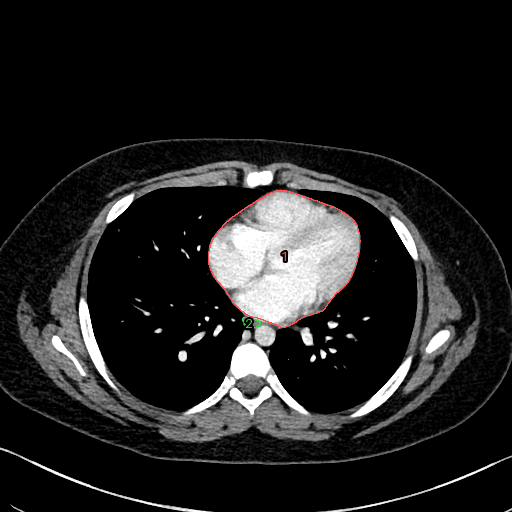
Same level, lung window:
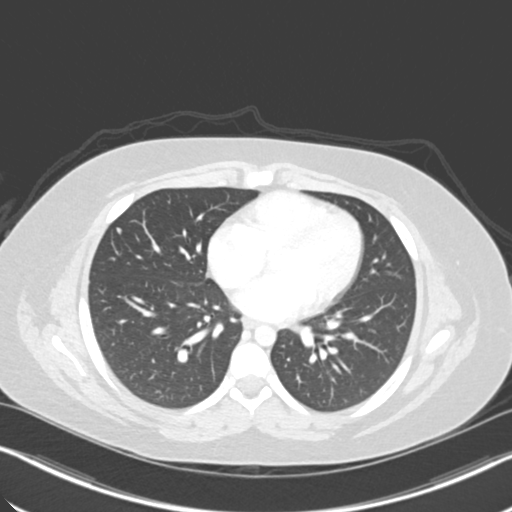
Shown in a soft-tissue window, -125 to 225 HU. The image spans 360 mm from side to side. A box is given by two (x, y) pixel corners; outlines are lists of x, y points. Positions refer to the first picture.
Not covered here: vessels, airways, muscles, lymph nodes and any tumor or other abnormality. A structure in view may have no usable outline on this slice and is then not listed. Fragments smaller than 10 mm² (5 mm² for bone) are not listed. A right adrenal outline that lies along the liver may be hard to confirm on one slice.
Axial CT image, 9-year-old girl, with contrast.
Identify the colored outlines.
1: heart
2: esophagus
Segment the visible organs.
The right lung is at outline (218, 186) (259, 192) (227, 217) (207, 244) (205, 276) (223, 291) (240, 314) (241, 336) (231, 352) (221, 382) (212, 393) (188, 407) (161, 407) (135, 395) (106, 362) (94, 334) (88, 304) (90, 265) (106, 229) (139, 198) (161, 188) with a hole (152, 240) (160, 249) (158, 252) (151, 245) with a hole (181, 247) (188, 253) (189, 259) (179, 250) with a hole (129, 301) (153, 314) (145, 316) (131, 306) with a hole (216, 323) (221, 323) (224, 328) (214, 338) (211, 332) with a hole (157, 327) (164, 331) (155, 334) (153, 331) with a hole (202, 329) (207, 329) (208, 333) (199, 342) (181, 345) (184, 339) with a hole (181, 348) (188, 352) (184, 362) (177, 360) (177, 351). Heart at outline (275, 190) (290, 191) (341, 210) (354, 220) (360, 240) (357, 261) (348, 282) (322, 311) (306, 315) (285, 327) (241, 311) (215, 279) (208, 264) (210, 243) (222, 225). Vertebral canal at (241, 375)-(259, 392). Esophagus at (242, 317)-(260, 328). The left lung is at outline (310, 191) (353, 196) (380, 212) (399, 237) (415, 273) (415, 314) (401, 360) (374, 393) (337, 411) (317, 411) (295, 399) (278, 378) (270, 360) (276, 333) (285, 328) (297, 333) (308, 348) (314, 346) (312, 328) (301, 323) (321, 314) (350, 285) (362, 255) (362, 232) (358, 222) (345, 209) (313, 197) (308, 194) with a hole (337, 311) (342, 313) (338, 319) (340, 325) (328, 330) (325, 322) with a hole (365, 315) (371, 317) (362, 322) (359, 318) with a hole (348, 331) (360, 341) (355, 342) (341, 335) with a hole (325, 335) (332, 335) (334, 338) (325, 344) (323, 342) with a hole (328, 345) (338, 351) (322, 360) (318, 355) (319, 348) (326, 349) with a hole (313, 351) (317, 356) (311, 364) (309, 357). Bone: outline (54, 336) (57, 336) (60, 339) (65, 348) (77, 360) (85, 374) (84, 375) (80, 373) (73, 361) (67, 355) (58, 350) (53, 345) (52, 338); outline (82, 300) (84, 301) (87, 307) (93, 336) (103, 362) (105, 373) (114, 386) (112, 386) (100, 373) (86, 347) (79, 317) (79, 307) (80, 302); outline (130, 195) (132, 195) (132, 199) (127, 207) (112, 220) (107, 221) (107, 216) (112, 207) (122, 198); outline (244, 344) (254, 344) (265, 354) (269, 365) (265, 376) (258, 376) (253, 373) (248, 373) (242, 377) (234, 377) (234, 382) (216, 402) (199, 411) (188, 413) (192, 408) (209, 398) (222, 385) (226, 377) (229, 379) (234, 376) (231, 370) (232, 357) (235, 350); outline (266, 386) (270, 389) (271, 394) (254, 409) (252, 414) (245, 406) (230, 395) (230, 390) (234, 387) (241, 393) (245, 399) (252, 400) (256, 398) (260, 394) (262, 389); (247, 171)-(271, 186); outline (270, 374) (272, 376) (274, 375) (277, 378) (277, 380) (284, 390) (302, 407) (306, 413) (302, 413) (290, 406) (276, 392) (267, 380); outline (409, 358) (410, 361) (407, 371) (403, 379) (394, 391) (383, 402) (372, 410) (361, 415) (353, 415) (372, 398) (403, 363); outline (392, 217) (401, 222) (412, 237) (417, 253) (416, 258) (414, 258) (411, 255) (402, 241) (392, 223); outline (443, 330) (446, 330) (449, 333) (446, 340) (434, 350) (428, 352) (426, 348) (432, 338). Body surface (skin): outline (176, 138) (259, 138) (370, 152) (410, 166) (445, 189) (486, 232) (510, 277) (511, 365) (493, 394) (455, 427) (396, 451) (352, 461) (270, 465) (149, 457) (75, 431) (29, 409) (2, 391) (1, 242) (53, 186) (86, 162) (124, 146).